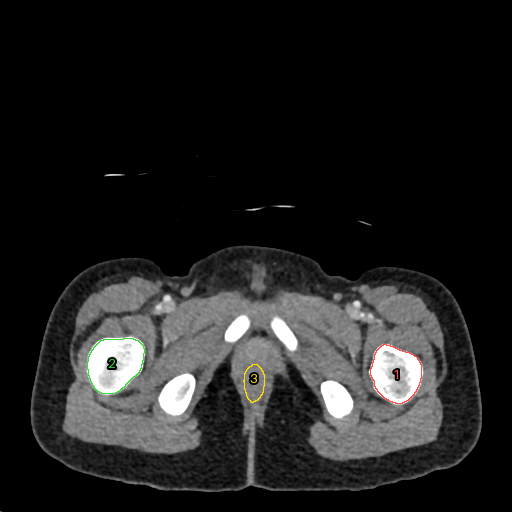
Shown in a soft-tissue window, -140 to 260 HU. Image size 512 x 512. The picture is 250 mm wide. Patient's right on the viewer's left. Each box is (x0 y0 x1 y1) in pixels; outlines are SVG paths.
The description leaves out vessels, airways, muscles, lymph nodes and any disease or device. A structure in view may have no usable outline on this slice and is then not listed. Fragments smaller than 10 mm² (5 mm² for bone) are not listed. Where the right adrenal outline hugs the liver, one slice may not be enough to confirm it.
Pediatric CT, axial slice, female, 5 years old, contrast given.
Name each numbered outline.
1: left proximal femur
2: right proximal femur
3: rectum
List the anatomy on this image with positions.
- Rectum: (243 364 264 402)
- Right proximal femur: outline M123 338H133L143 345L144 353L141 368L119 391L115 393H101L94 388L90 381L87 369L88 356L100 340Z
- Left proximal femur: (370 344 421 403)
- Other bones: (158 373 195 415); (224 315 249 341); outline M274 318H279L282 320L295 337L296 346L294 349H289L275 333L271 325Z; (321 380 352 418)
- Skin surface: outline M241 245L295 252L343 276L378 267H399L421 272L444 285L456 300L465 320L481 396L479 435L468 454L446 469L366 490L282 492L246 489L221 493L168 491L111 481L76 471L49 455L34 435L30 403L46 324L68 284L87 268L108 260L142 258L169 272H181L213 252Z